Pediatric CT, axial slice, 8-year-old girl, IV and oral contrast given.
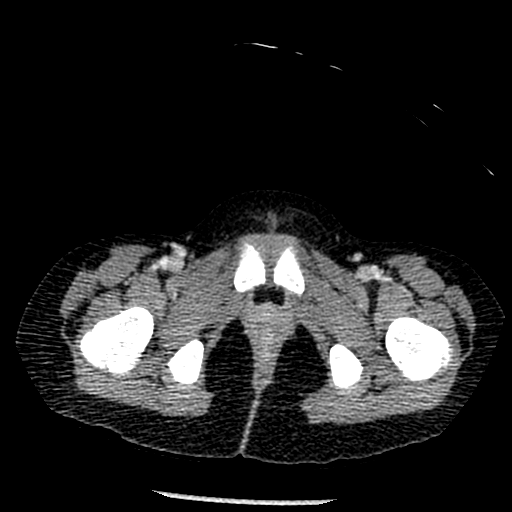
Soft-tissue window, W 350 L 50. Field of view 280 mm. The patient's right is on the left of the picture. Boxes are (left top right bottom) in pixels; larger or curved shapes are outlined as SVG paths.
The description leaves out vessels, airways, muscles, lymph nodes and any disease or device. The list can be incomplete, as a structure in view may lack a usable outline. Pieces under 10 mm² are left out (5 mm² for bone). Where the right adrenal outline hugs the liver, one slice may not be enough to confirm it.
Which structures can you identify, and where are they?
Right proximal femur: outline M133 308L144 309L152 320L151 335L135 367L125 374L113 373L96 367L82 353L84 338L98 323Z
Left proximal femur: outline M399 318L413 319L439 331L449 340L451 353L440 372L424 379H411L400 370L388 353L385 344L389 327Z
Other bones: outline M193 340L199 341L203 346V355L200 364V370L195 381L191 383H182L173 378L174 376L169 369L170 367L168 363L183 346Z; outline M247 245L252 246L258 253V256L263 264V268L265 271V280L262 283L255 284L249 288L240 291L235 287L234 279L236 272L240 266V262L243 258L242 255Z; outline M288 248L293 254L303 279L304 289L300 293L288 289L285 286L274 281V268L277 265L278 260L283 252Z; outline M337 344L342 345L351 352L359 361L362 367L361 373L359 375L360 378L351 385L353 386H349L346 388L339 387L333 381L329 356L331 348Z
Skin surface: outline M267 189L294 192L315 200L348 230L363 238L416 242L449 252L466 262L481 277L499 305L501 324L483 372L447 425L425 441L366 458L323 464L278 465L244 458L208 459L156 451L55 412L34 383L17 341L24 309L48 270L63 255L87 242L122 234L181 232L224 200L243 192Z